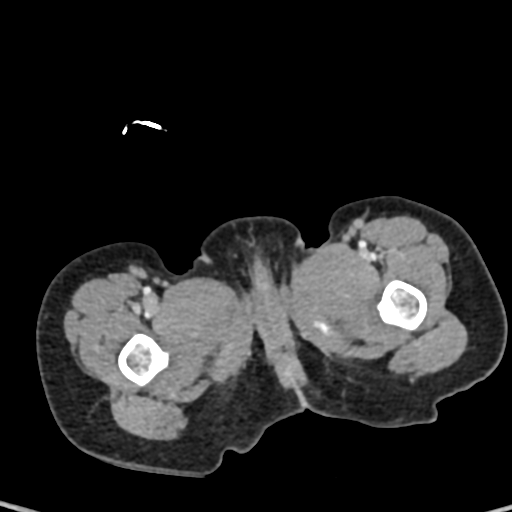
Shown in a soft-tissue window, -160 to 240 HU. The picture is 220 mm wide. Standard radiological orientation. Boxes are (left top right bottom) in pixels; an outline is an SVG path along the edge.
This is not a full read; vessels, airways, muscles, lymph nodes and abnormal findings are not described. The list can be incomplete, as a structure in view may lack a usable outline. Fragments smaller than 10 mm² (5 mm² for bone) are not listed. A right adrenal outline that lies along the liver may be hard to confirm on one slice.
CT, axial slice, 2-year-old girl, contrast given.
Structures:
Right proximal femur: (117 333 169 385)
Left proximal femur: (377 279 427 330)
Skin surface: outline M378 196L413 200L457 222L477 247L510 316V343L498 364L482 380L448 399L430 419L403 427H377L317 414L296 415L277 423L252 446L200 476L149 473L111 465L81 451L62 432L50 410L40 378L36 324L50 283L75 258L105 245L133 242L151 248L170 265L180 267L194 257L214 229L230 220L249 216L276 217L314 239L325 231L339 209L352 202Z